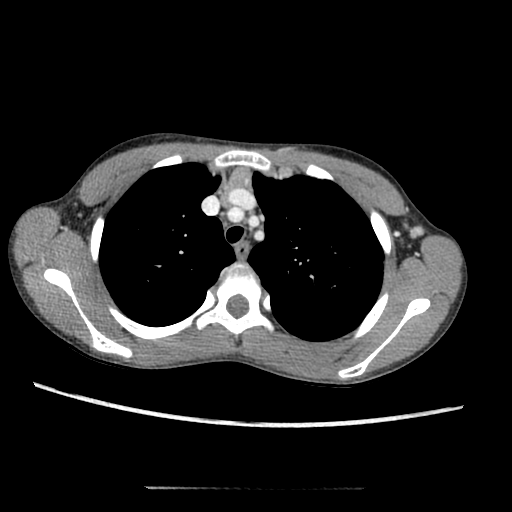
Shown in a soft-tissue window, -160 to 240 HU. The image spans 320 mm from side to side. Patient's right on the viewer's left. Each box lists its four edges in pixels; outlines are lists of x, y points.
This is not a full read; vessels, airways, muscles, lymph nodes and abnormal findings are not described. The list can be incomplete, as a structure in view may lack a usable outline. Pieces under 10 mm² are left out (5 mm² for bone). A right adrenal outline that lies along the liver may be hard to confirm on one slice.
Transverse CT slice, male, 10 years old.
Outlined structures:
Spinal canal: left=226, top=294, right=248, bottom=318
Right lung: outline (190, 162) (204, 166) (212, 178) (218, 177) (214, 191) (201, 200) (199, 208) (221, 223) (222, 237) (231, 247) (234, 259) (220, 269) (194, 311) (168, 325) (146, 325) (118, 306) (104, 282) (100, 269) (104, 225) (110, 211) (145, 174) (157, 168)
Left lung: outline (256, 173) (274, 180) (287, 180) (293, 176) (328, 180) (336, 184) (368, 220) (383, 253) (381, 284) (370, 309) (350, 331) (331, 339) (314, 341) (291, 333) (275, 317) (270, 293) (248, 261) (252, 249) (266, 237) (266, 216) (252, 183)
Thymus: outline (240, 167) (250, 169) (251, 185) (254, 192) (253, 193) (251, 193) (243, 187) (225, 186) (232, 172) (236, 168)
Esophagus: left=235, top=240, right=249, bottom=259
Skeleton: outline (47, 269) (59, 270) (69, 278) (72, 291) (79, 308) (88, 321) (106, 338) (129, 349) (131, 355) (126, 357) (118, 353) (102, 351) (94, 347) (93, 338) (90, 330) (72, 298) (62, 288) (49, 282) (44, 277) (44, 272); left=91, top=219, right=103, bottom=259; outline (208, 291) (212, 294) (214, 298) (212, 305) (195, 315) (187, 326) (175, 333) (163, 337) (147, 339) (137, 336) (125, 328) (110, 311) (110, 309) (113, 309) (133, 322) (151, 328) (171, 326) (192, 316) (204, 303); left=154, top=155, right=181, bottom=167; outline (235, 274) (248, 277) (251, 275) (260, 291) (257, 303) (259, 313) (269, 322) (271, 328) (264, 325) (254, 325) (235, 333) (219, 322) (210, 322) (201, 328) (198, 327) (198, 319) (217, 305) (218, 289) (228, 276) (233, 276) with a hole (237, 293) (240, 293) (248, 300) (249, 310) (245, 315) (236, 319) (228, 313) (225, 304) (232, 295); left=216, top=150, right=269, bottom=169; left=263, top=296, right=269, bottom=308; left=306, top=165, right=331, bottom=178; outline (418, 298) (425, 298) (429, 300) (429, 306) (423, 312) (416, 314) (408, 319) (399, 329) (398, 332) (372, 358) (365, 369) (360, 374) (342, 377) (338, 373) (341, 370) (350, 368) (362, 362) (377, 349) (398, 326) (406, 312) (409, 303) (412, 300); outline (385, 294) (387, 295) (387, 301) (377, 321) (368, 331) (359, 336) (356, 336) (366, 316) (378, 300); outline (374, 212) (383, 220) (388, 231) (390, 238) (390, 249) (388, 252) (382, 246) (372, 226) (371, 216)
Outer skin contour: outline (163, 132) (243, 142) (326, 144) (346, 148) (374, 161) (396, 180) (419, 211) (447, 233) (461, 250) (467, 280) (453, 321) (426, 351) (411, 362) (383, 378) (348, 387) (305, 383) (232, 361) (138, 371) (107, 365) (77, 352) (47, 328) (21, 298) (10, 270) (10, 235) (18, 219) (28, 209) (64, 194) (106, 151) (126, 140)